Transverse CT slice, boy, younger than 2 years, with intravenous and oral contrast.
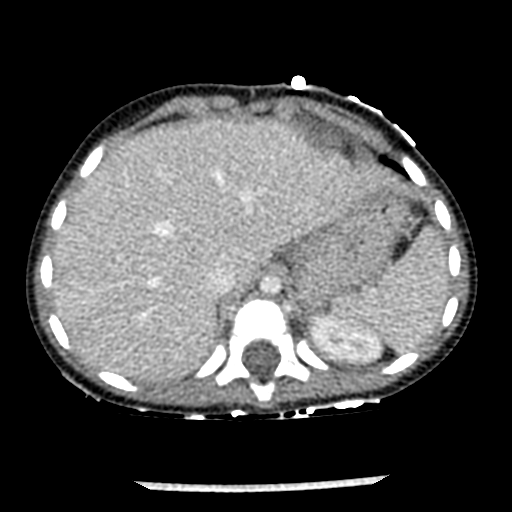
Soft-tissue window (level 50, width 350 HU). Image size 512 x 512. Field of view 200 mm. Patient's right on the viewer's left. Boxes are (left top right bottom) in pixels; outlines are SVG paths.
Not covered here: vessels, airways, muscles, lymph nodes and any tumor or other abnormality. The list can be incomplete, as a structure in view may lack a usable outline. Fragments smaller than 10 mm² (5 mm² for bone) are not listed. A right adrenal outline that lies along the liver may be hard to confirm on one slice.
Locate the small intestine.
At (290 260 363 301).
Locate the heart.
Outline M291 121L313 122L330 128L343 135L350 141L353 146V152L347 155L328 149L304 134L293 124L290 123Z.
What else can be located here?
- Spinal canal: (241 339 281 379)
- Liver: outline M251 116L272 118L287 124L314 144L335 154L390 168L401 176L403 185L382 187L335 217L285 241L245 285L240 284L230 268L224 265L213 267L206 279L216 298L213 345L206 360L190 373L171 381L146 382L90 366L71 345L52 295L53 259L58 235L79 190L105 157L137 134L182 120Z
- Spleen: outline M428 224L438 225L445 237L447 298L441 317L428 339L414 351L398 355L370 331L334 315L328 308L333 297L355 294L372 285Z
- Stomach: outline M390 186L400 188L407 195L412 216L388 266L375 277L364 279L333 261H295L281 252L280 248L285 243L337 218Z
- Left kidney: outline M316 308L337 317L351 326L370 333L381 344L383 353L370 361L359 364L338 361L322 354L312 342L309 329Z
- Skeleton: (40 256 52 287); (49 315 69 348); (51 201 66 229); (80 147 102 177); (99 372 136 390); (197 345 225 377); outline M254 299L271 301L279 308L285 323L283 333L290 336L296 360L309 373L305 380L285 373L277 376L275 371L281 361L279 348L270 339L261 337L248 342L241 353V363L249 375L234 377L221 385L217 382L216 377L225 368L230 357L229 342L234 334L235 318L239 310Z; (251 383 273 400); (297 340 327 369); (383 353 417 373); (403 157 425 185); (435 200 450 229); (442 298 457 325); (449 246 460 275)
- Outer skin contour: outline M191 83H285L296 90L312 85L322 86L383 115L421 153L457 201L469 229L477 265V291L471 317L456 345L437 366L409 386L373 402L350 399L329 407L310 406L276 416L250 414L236 409L213 418L199 415L183 418L95 399L59 371L36 334L26 301L28 253L42 207L76 149L99 122L121 106L150 92Z